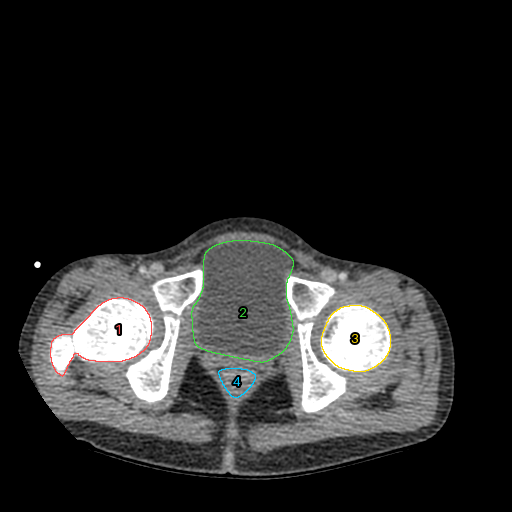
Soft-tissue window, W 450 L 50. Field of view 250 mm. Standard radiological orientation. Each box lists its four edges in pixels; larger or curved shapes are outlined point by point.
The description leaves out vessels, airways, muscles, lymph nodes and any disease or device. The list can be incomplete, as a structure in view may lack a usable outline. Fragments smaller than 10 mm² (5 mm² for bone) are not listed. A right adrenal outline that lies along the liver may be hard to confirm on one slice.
Pediatric CT, axial slice, female aged 8, with intravenous contrast.
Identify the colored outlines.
1: right proximal femur
2: urinary bladder
3: left proximal femur
4: rectum
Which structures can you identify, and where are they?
Urinary bladder: outline (232, 240) (273, 244) (293, 260) (286, 283) (293, 326) (291, 339) (281, 353) (267, 361) (207, 351) (194, 342) (191, 311) (203, 286) (204, 254) (212, 246). Rectum: outline (225, 368) (247, 369) (255, 374) (255, 379) (251, 386) (243, 394) (238, 397) (233, 397) (229, 394) (222, 384) (218, 374) (219, 370). Right proximal femur: outline (117, 297) (139, 303) (149, 314) (151, 335) (146, 348) (136, 356) (122, 361) (88, 360) (75, 353) (64, 374) (62, 376) (57, 373) (50, 357) (53, 338) (61, 334) (71, 334) (98, 305). The left proximal femur is at outline (349, 305) (365, 306) (378, 314) (386, 323) (390, 334) (390, 347) (385, 358) (365, 371) (338, 367) (326, 356) (321, 346) (322, 332) (330, 315) (340, 307). Other bones: outline (169, 315) (179, 320) (179, 326) (171, 363) (168, 389) (160, 400) (148, 402) (135, 394) (126, 373) (131, 365) (161, 345) (165, 334) (164, 316); outline (198, 269) (202, 273) (202, 281) (200, 291) (195, 299) (185, 306) (179, 315) (170, 309) (162, 310) (153, 290) (154, 284) (160, 280) (192, 272); outline (291, 276) (326, 284) (334, 291) (323, 307) (311, 319) (307, 317) (299, 319) (289, 303) (287, 297) (287, 283); outline (310, 322) (312, 323) (312, 328) (309, 344) (316, 359) (345, 378) (345, 391) (326, 406) (314, 412) (307, 412) (302, 407) (303, 367) (298, 331) (298, 324). The outer skin contour is at outline (234, 217) (255, 217) (275, 222) (322, 252) (397, 271) (419, 283) (432, 295) (447, 322) (454, 357) (451, 407) (445, 421) (432, 436) (403, 451) (336, 469) (284, 478) (243, 479) (175, 473) (117, 459) (93, 448) (64, 425) (34, 383) (20, 350) (24, 322) (44, 284) (57, 271) (76, 260) (100, 254) (159, 250) (210, 223).